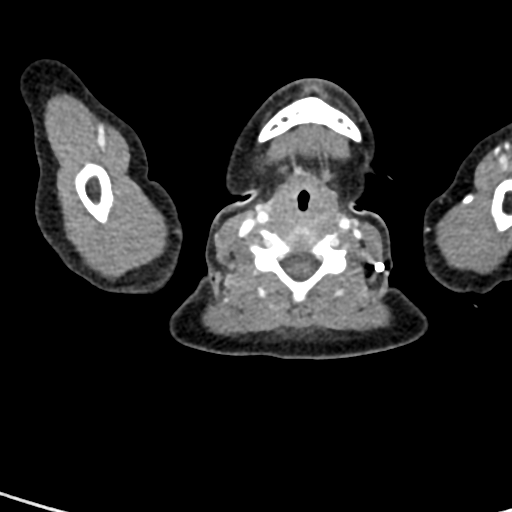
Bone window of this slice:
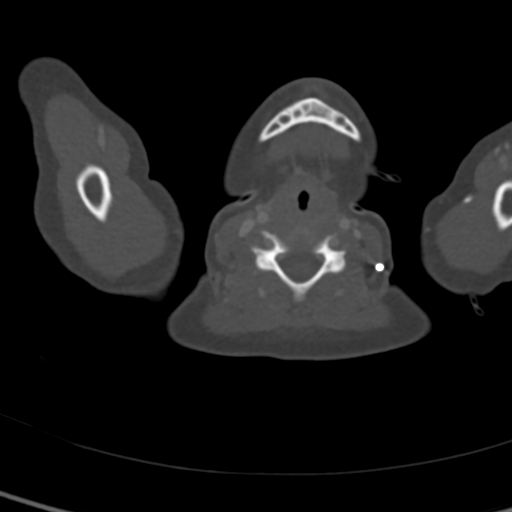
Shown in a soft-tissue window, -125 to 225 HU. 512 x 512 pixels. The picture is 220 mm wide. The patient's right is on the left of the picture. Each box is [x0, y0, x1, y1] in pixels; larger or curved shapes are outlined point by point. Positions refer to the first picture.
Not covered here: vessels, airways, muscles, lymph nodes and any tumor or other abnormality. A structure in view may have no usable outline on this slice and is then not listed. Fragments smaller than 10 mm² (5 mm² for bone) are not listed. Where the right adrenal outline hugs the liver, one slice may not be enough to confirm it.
Axial CT, male aged 3, contrast given.
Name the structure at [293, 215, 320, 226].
Esophagus.
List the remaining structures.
- Spinal canal: [282, 253, 316, 280]
- Skeleton: [76, 164, 112, 221]; outline 265,231 276,235 287,246 287,251 278,259 278,263 287,276 294,281 305,281 319,269 322,259 314,252 314,247 330,235 336,240 334,247 344,252 345,266 337,273 323,275 301,299 297,299 290,288 275,273 263,271 255,264 255,256 252,248 254,246 264,247 266,245 263,235; outline 304,98 317,98 345,115 357,128 359,138 353,139 322,123 307,122 293,125 266,140 260,139 260,133 263,128 277,113; [492, 180, 510, 229]
- Outer skin contour: outline 40,60 54,60 67,66 129,125 141,142 153,176 173,201 183,229 183,248 173,275 161,289 145,294 101,289 66,266 44,238 35,214 37,165 32,127 21,94 24,72; outline 303,79 320,79 340,87 357,103 371,127 374,162 365,188 365,202 388,232 393,277 421,312 423,328 415,339 404,345 333,359 226,355 189,347 172,332 171,313 202,270 206,236 227,198 226,172 234,143 248,119 270,95; outline 510,124 510,282 478,294 459,293 440,284 426,266 421,242 424,216 470,151 485,137